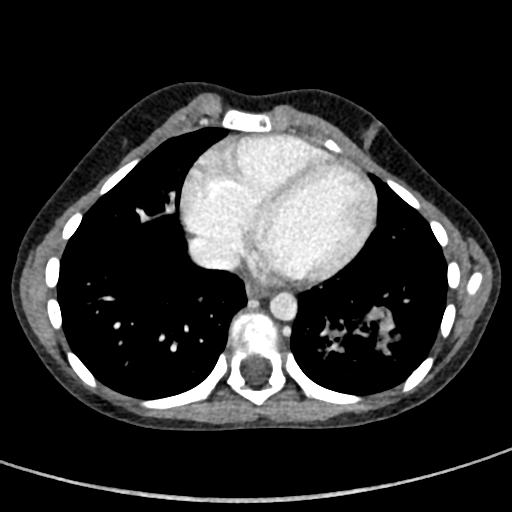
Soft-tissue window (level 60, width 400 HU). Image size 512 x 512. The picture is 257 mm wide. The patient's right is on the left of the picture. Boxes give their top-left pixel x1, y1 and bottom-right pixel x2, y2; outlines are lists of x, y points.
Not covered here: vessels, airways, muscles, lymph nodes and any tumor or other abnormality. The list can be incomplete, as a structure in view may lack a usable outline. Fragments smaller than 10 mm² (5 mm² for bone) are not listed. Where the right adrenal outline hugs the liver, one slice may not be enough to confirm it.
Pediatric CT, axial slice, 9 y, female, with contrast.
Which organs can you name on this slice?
Right lung, nipple region of the right breast, heart, spinal canal, esophagus, left lung and nipple region of the left breast.
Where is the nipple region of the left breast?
Outline [376, 118, 384, 125, 384, 128, 383, 131, 373, 142, 370, 154, 367, 155, 360, 147, 360, 136, 364, 129].
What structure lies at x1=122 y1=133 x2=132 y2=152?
Nipple region of the right breast.
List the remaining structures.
Right lung: outline [207, 128, 221, 129, 223, 134, 203, 149, 185, 173, 178, 176, 179, 187, 167, 190, 162, 185, 159, 187, 163, 207, 149, 213, 141, 205, 134, 204, 133, 211, 141, 226, 164, 217, 173, 218, 181, 231, 188, 261, 202, 270, 226, 272, 240, 280, 245, 302, 229, 318, 223, 348, 211, 370, 198, 383, 162, 397, 129, 395, 99, 379, 72, 348, 64, 330, 58, 300, 60, 263, 84, 217, 103, 196, 165, 142] with a hole [103, 293, 112, 293, 118, 300, 96, 302, 90, 306, 77, 305, 79, 301, 89, 301] with a hole [117, 319, 122, 321, 122, 326, 115, 332, 111, 325] with a hole [160, 329, 166, 332, 167, 339, 158, 344] with a hole [170, 331, 180, 341, 174, 354, 167, 349, 172, 337]
Heart: outline [268, 132, 296, 136, 354, 164, 369, 178, 376, 197, 373, 225, 359, 249, 334, 273, 305, 287, 276, 289, 236, 271, 199, 265, 189, 252, 189, 232, 182, 221, 180, 198, 191, 168, 207, 150, 229, 135]
Spinal canal: x1=240 y1=356 x2=271 y2=385
Esophagus: x1=245 y1=280 x2=270 y2=299
Left lung: outline [375, 180, 412, 208, 429, 227, 445, 263, 445, 305, 427, 352, 404, 379, 370, 393, 347, 393, 325, 387, 304, 372, 292, 350, 292, 334, 302, 312, 302, 295, 318, 291, 323, 295, 327, 286, 339, 282, 370, 249, 380, 229] with a hole [384, 289, 392, 293, 387, 300, 381, 299] with a hole [404, 295, 412, 298, 408, 306, 399, 302] with a hole [372, 303, 385, 303, 390, 307, 396, 322, 408, 337, 408, 348, 395, 352, 397, 358, 406, 363, 401, 368, 390, 358, 370, 354, 371, 343, 358, 336, 346, 338, 346, 354, 332, 354, 323, 362, 315, 351, 323, 341, 318, 339, 312, 346, 302, 335, 309, 325, 312, 328, 310, 335, 314, 337, 323, 325, 324, 313, 331, 319, 341, 315, 348, 319, 360, 315]
Skeleton: x1=45 y1=258 x2=59 y2=287; x1=47 y1=299 x2=61 y2=328; x1=62 y1=213 x2=81 y2=238; x1=68 y1=353 x2=95 y2=386; outline [134, 160, 137, 161, 136, 163, 122, 178, 105, 192, 100, 192, 103, 185, 111, 176, 119, 169]; outline [222, 354, 225, 357, 226, 370, 204, 398, 179, 406, 173, 406, 168, 408, 153, 408, 148, 407, 144, 404, 148, 401, 175, 396, 194, 388, 211, 373]; x1=223 y1=110 x2=271 y2=131; outline [243, 315, 266, 316, 271, 321, 276, 335, 274, 346, 280, 356, 281, 371, 285, 379, 282, 386, 260, 404, 244, 397, 227, 381, 231, 373, 231, 361, 237, 349, 237, 342, 232, 335, 232, 329, 235, 321] with a hole [252, 352, 259, 353, 270, 359, 273, 367, 269, 379, 272, 386, 270, 388, 260, 391, 240, 388, 244, 380, 239, 372, 239, 363, 242, 358]; outline [288, 354, 292, 355, 294, 361, 301, 371, 314, 383, 328, 390, 341, 394, 355, 396, 358, 399, 353, 403, 339, 404, 327, 402, 307, 395, 302, 387, 286, 369]; x1=325 y1=140 x2=339 y2=151; outline [388, 180, 396, 183, 408, 191, 417, 200, 419, 207, 416, 208, 404, 200, 389, 185]; x1=404 y1=358 x2=432 y2=390; x1=430 y1=221 x2=447 y2=245; x1=441 y1=305 x2=455 y2=336; x1=448 y1=262 x2=460 y2=287; x1=467 y1=273 x2=481 y2=294
Outer skin contour: outline [182, 82, 206, 82, 251, 94, 316, 89, 342, 96, 375, 116, 474, 216, 497, 255, 499, 293, 477, 346, 443, 388, 402, 413, 362, 425, 322, 429, 189, 431, 142, 427, 109, 417, 77, 399, 55, 379, 27, 339, 13, 306, 12, 275, 22, 239, 54, 191, 124, 112, 152, 92]